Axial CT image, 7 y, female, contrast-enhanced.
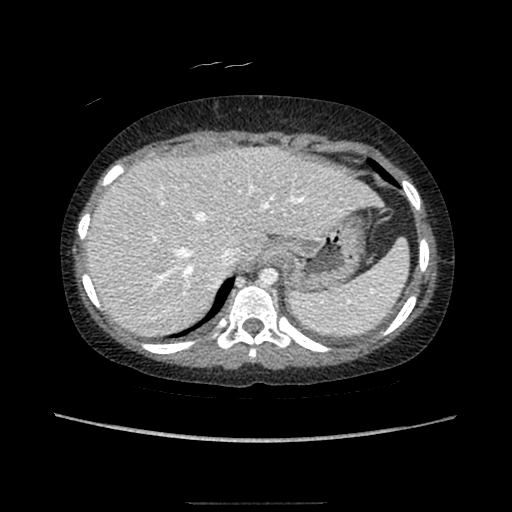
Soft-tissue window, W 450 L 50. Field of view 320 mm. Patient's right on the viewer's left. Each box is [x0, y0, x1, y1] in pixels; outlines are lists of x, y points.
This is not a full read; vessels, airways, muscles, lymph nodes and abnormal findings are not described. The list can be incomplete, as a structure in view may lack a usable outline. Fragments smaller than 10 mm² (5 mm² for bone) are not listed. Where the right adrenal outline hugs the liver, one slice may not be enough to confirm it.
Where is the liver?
Outline 243,146 279,148 298,158 342,172 372,189 383,206 361,207 344,213 315,239 269,233 253,260 223,280 208,311 195,323 175,333 147,337 124,328 102,303 88,265 89,229 101,199 127,170 140,162; 127.2 cm².
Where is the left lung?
At [371, 162, 393, 182].
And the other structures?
- Spinal canal: [243, 319, 262, 335]
- Right lung: outline 228,279 231,279 233,284 219,310 211,316 209,315 209,313 214,304 218,291 225,281; 1.4 cm²
- Spleen: outline 401,237 406,240 408,247 406,280 392,307 374,327 355,335 334,336 310,329 292,313 287,302 287,290 315,293 345,285 377,264; 22.9 cm²
- Stomach: outline 351,214 359,215 365,225 363,251 355,271 347,279 331,287 314,290 298,290 292,287 288,279 286,262 272,253 273,245 277,242 302,244 315,242 324,237 339,220; 16.9 cm²
- Bones: [78, 214, 90, 238]; outline 84,275 87,275 91,280 99,306 94,304 85,290 82,281; [103, 165, 123, 185]; outline 183,342 189,342 190,344 186,348 171,353 155,353 144,347 145,344 170,344; outline 249,286 260,287 270,296 276,313 276,327 280,333 283,332 279,328 279,321 284,317 299,332 324,346 326,350 313,351 305,348 291,336 288,337 290,339 289,343 283,347 267,340 259,344 238,341 227,348 221,347 218,344 218,338 230,325 230,306 233,305 238,292 with a hole 249,317 257,317 264,324 263,329 253,339 241,326; outline 410,297 415,298 415,303 407,317 393,330 384,334 383,333 390,326 403,307 403,305; outline 404,181 409,183 417,192 420,201 419,208 417,209 413,205 404,191 402,183; outline 422,240 426,242 429,252 428,263 423,271 419,263 420,242
- Skin surface: outline 235,94 297,96 358,108 392,128 425,164 449,214 454,273 441,324 417,355 383,371 338,381 313,385 226,387 146,375 104,357 81,336 64,294 60,236 66,209 83,174 99,152 136,120 181,102